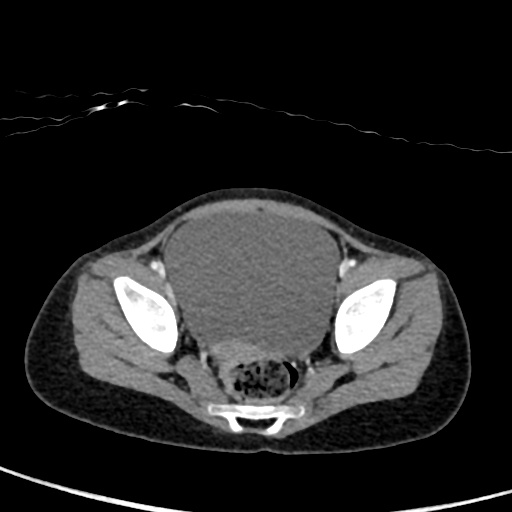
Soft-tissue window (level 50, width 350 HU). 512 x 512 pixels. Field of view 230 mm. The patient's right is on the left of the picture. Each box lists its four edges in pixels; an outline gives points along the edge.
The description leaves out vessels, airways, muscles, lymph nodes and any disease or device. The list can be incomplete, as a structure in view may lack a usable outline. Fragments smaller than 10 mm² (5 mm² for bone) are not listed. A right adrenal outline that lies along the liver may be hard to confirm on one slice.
Axial CT image, 3-year-old female.
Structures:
The urinary bladder is at outline (238, 209) (306, 220) (323, 228) (335, 241) (339, 257) (329, 323) (319, 342) (303, 354) (275, 357) (240, 340) (224, 340) (203, 348) (183, 315) (163, 256) (168, 239) (180, 226) (194, 218); 41.7 cm². The uterus and cervix are at left=213, top=341, right=255, bottom=358; 1.2 cm². Large intestine at outline (241, 358) (245, 359) (245, 363) (232, 379) (229, 385) (229, 389) (227, 390) (218, 376) (218, 366) (220, 362) (223, 360) (234, 360); 1.1 cm². Rectum: outline (260, 356) (293, 362) (300, 373) (298, 384) (289, 395) (274, 402) (250, 403) (233, 398) (230, 395) (230, 386) (234, 378) (243, 369) (248, 358); 5.3 cm². Bones at outline (120, 277) (129, 278) (155, 292) (171, 307) (175, 317) (177, 338) (174, 347) (170, 351) (161, 351) (152, 347) (133, 329) (116, 294) (114, 283); outline (211, 406) (297, 406) (300, 407) (303, 411) (301, 414) (295, 417) (286, 418) (275, 432) (270, 432) (269, 429) (276, 421) (276, 418) (273, 416) (238, 416) (236, 418) (236, 422) (239, 427) (235, 430) (231, 427) (229, 421) (224, 416) (210, 413) (209, 408); outline (379, 280) (391, 280) (395, 285) (385, 321) (377, 334) (363, 347) (350, 353) (344, 353) (338, 348) (336, 342) (338, 311) (350, 295). Skin surface: outline (233, 187) (275, 188) (301, 195) (368, 230) (414, 248) (442, 271) (461, 308) (471, 358) (465, 397) (442, 428) (410, 443) (360, 452) (319, 455) (224, 453) (165, 445) (114, 433) (70, 418) (40, 399) (26, 374) (26, 342) (44, 300) (62, 274) (86, 253) (148, 224) (187, 200) (213, 190).